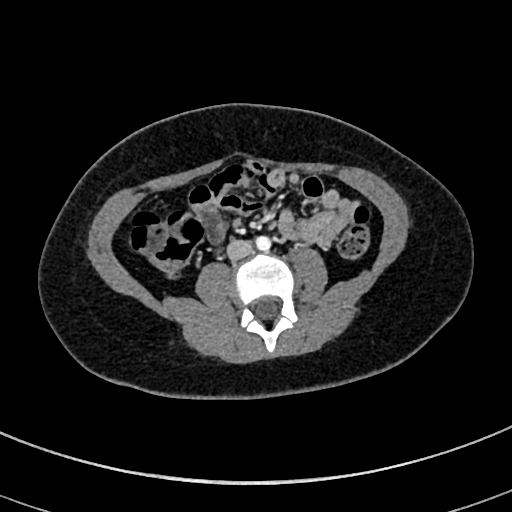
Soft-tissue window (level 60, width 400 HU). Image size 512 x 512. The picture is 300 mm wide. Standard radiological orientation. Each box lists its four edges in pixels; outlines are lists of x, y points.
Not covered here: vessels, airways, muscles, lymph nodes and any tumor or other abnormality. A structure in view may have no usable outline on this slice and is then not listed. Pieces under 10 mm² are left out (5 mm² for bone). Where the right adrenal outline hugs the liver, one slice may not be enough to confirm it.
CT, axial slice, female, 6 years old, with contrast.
Outlined structures:
The large bowel is at outline (175, 209) (183, 209) (195, 215) (203, 224) (206, 233) (204, 240) (193, 251) (189, 264) (182, 270) (181, 277) (170, 279) (142, 255) (129, 248) (129, 226) (130, 218) (139, 210) (155, 212) (163, 223) (166, 221) (167, 214); outline (360, 204) (369, 207) (372, 214) (372, 218) (369, 223) (370, 243) (367, 251) (363, 255) (351, 260) (342, 257) (338, 253) (336, 249) (336, 243) (343, 232) (352, 223) (352, 212) (354, 207). The small bowel is at outline (247, 158) (261, 162) (268, 172) (273, 168) (281, 168) (285, 174) (285, 186) (273, 195) (264, 207) (248, 217) (220, 209) (222, 218) (229, 222) (229, 226) (224, 240) (213, 246) (208, 241) (204, 222) (188, 205) (186, 194) (192, 186) (205, 182) (225, 166) (243, 162); outline (311, 174) (319, 176) (326, 191) (333, 188) (338, 191) (343, 199) (361, 201) (352, 207) (351, 221) (332, 240) (330, 247) (326, 250) (310, 242) (290, 240) (277, 227) (280, 211) (283, 207) (291, 210) (295, 220) (308, 218) (324, 208) (319, 197) (307, 198) (302, 195) (300, 188) (302, 179); left=288, top=173, right=299, bottom=183. Bone at outline (257, 256) (268, 256) (280, 260) (286, 265) (293, 280) (291, 300) (297, 319) (291, 327) (278, 334) (271, 351) (268, 350) (264, 339) (259, 334) (248, 331) (247, 326) (241, 324) (245, 309) (253, 316) (250, 320) (257, 322) (268, 332) (271, 332) (283, 317) (281, 313) (283, 300) (278, 295) (263, 294) (247, 303) (240, 296) (237, 285) (238, 270). Body surface (skin) at outline (237, 102) (302, 108) (357, 126) (424, 168) (461, 206) (473, 243) (473, 271) (467, 294) (450, 320) (400, 364) (365, 379) (312, 392) (261, 399) (179, 399) (118, 385) (93, 374) (67, 351) (52, 330) (38, 290) (40, 257) (58, 213) (85, 172) (111, 147) (148, 124) (196, 108).